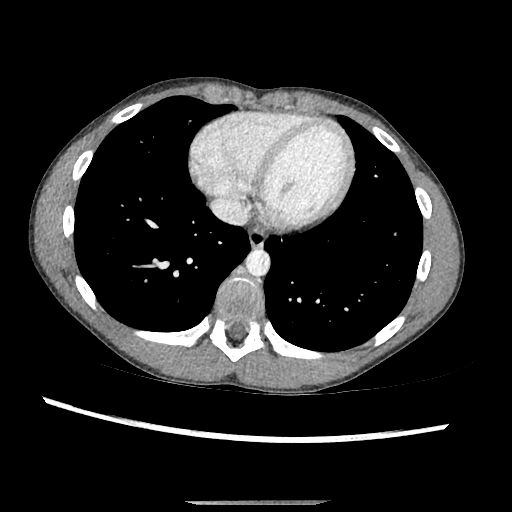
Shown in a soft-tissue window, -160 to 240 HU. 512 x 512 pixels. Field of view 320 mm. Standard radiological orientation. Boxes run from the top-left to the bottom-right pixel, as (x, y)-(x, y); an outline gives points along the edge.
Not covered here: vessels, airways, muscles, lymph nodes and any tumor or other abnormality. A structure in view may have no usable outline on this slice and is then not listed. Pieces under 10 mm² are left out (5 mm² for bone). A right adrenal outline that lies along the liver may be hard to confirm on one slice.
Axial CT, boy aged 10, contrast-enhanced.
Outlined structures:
The vertebral canal is at outline (233, 320) (243, 322) (246, 327) (244, 335) (239, 339) (233, 339) (228, 334) (227, 327). The right lung is at outline (172, 96) (188, 96) (213, 106) (231, 106) (226, 113) (202, 123) (191, 138) (187, 148) (187, 173) (205, 199) (206, 208) (219, 221) (245, 231) (249, 250) (221, 280) (209, 310) (198, 323) (178, 331) (153, 331) (119, 321) (98, 300) (76, 259) (74, 209) (82, 177) (104, 139) (123, 122) with a hole (145, 217) (159, 227) (156, 230) (149, 227) (143, 220) with a hole (153, 257) (168, 259) (170, 266) (165, 270) (131, 266) (133, 263) (150, 263); area 104.4 cm². The left lung is at outline (340, 116) (366, 130) (392, 152) (403, 167) (421, 215) (421, 254) (407, 300) (388, 323) (362, 343) (336, 351) (321, 351) (295, 345) (274, 328) (266, 312) (264, 291) (272, 258) (264, 243) (271, 236) (282, 242) (284, 238) (303, 234) (325, 222) (342, 205) (356, 173) (356, 152) (338, 119); area 84.2 cm². Heart at outline (245, 109) (327, 116) (340, 124) (354, 151) (354, 173) (342, 201) (327, 218) (299, 233) (276, 235) (250, 226) (227, 223) (212, 212) (206, 197) (190, 177) (190, 145) (207, 122); area 65.9 cm². Esophagus: outline (251, 229) (260, 231) (266, 236) (262, 243) (262, 248) (251, 248) (248, 235); area 1.1 cm². The bone is at outline (68, 206) (70, 206) (73, 211) (73, 230) (66, 236) (63, 231) (62, 220) (64, 210); outline (86, 151) (91, 152) (91, 159) (84, 172) (77, 179) (74, 179) (72, 175) (73, 166) (77, 159); outline (77, 276) (82, 278) (92, 291) (94, 296) (95, 308) (90, 306) (79, 292) (75, 282); outline (134, 104) (141, 104) (141, 106) (136, 113) (131, 117) (120, 122) (115, 122) (112, 120) (118, 112); outline (205, 318) (207, 318) (208, 320) (208, 328) (191, 345) (173, 345) (154, 342) (147, 340) (136, 333) (140, 331) (182, 332) (197, 326); outline (217, 320) (223, 322) (225, 343) (228, 347) (238, 349) (245, 344) (244, 342) (251, 328) (250, 322) (254, 322) (259, 326) (259, 335) (263, 343) (262, 346) (253, 351) (248, 352) (234, 362) (232, 361) (221, 349) (213, 343) (210, 338) (210, 335) (213, 331); outline (268, 322) (273, 330) (286, 342) (299, 348) (318, 353) (320, 356) (317, 358) (297, 358) (282, 355) (275, 350) (272, 343) (264, 332) (265, 325); outline (375, 127) (383, 130) (389, 135) (397, 144) (399, 150) (394, 151) (382, 143) (373, 131); outline (399, 317) (403, 317) (404, 319) (399, 329) (385, 341) (376, 345) (376, 335) (393, 320); outline (417, 188) (421, 188) (430, 199) (432, 209) (431, 214) (428, 218) (423, 215) (418, 205) (416, 199); outline (425, 251) (428, 251) (430, 253) (431, 261) (428, 274) (425, 279) (422, 280) (417, 276) (417, 271) (420, 258). Body surface (skin) at outline (195, 76) (224, 78) (257, 88) (299, 86) (343, 94) (373, 109) (413, 149) (446, 192) (463, 241) (464, 262) (459, 287) (448, 308) (431, 326) (403, 348) (342, 385) (304, 395) (274, 395) (226, 385) (181, 385) (153, 377) (113, 351) (55, 297) (34, 265) (28, 242) (30, 211) (46, 170) (84, 127) (126, 97) (158, 82).